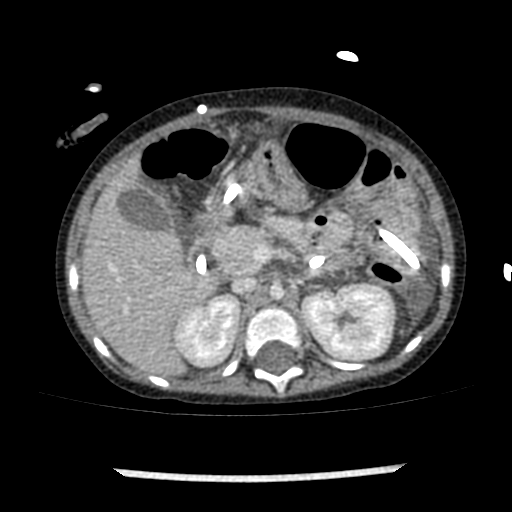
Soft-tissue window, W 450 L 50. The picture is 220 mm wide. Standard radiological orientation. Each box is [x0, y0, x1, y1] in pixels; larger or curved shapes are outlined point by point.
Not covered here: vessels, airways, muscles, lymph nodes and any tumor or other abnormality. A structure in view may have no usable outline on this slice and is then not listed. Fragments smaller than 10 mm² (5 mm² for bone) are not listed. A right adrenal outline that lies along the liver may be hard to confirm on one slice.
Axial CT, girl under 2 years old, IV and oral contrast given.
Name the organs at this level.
Liver, gallbladder, large intestine, right kidney, duodenum, stomach, pancreas, small intestine, spinal canal and left kidney.
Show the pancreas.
Outline 238,226 250,226 263,230 272,237 273,242 270,245 259,244 253,250 251,257 256,261 262,261 261,268 258,271 234,277 230,273 229,263 230,234 231,231; about 2.9 cm² on this slice.
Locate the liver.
Outline 136,149 139,156 134,186 122,190 114,200 118,216 139,230 176,237 185,267 195,276 214,274 218,281 214,293 185,308 177,318 172,342 188,367 187,374 182,377 155,375 124,359 94,325 84,297 83,254 90,217 104,190; about 27.6 cm² on this slice.
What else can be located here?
Gallbladder: outline 134,189 141,189 150,192 160,200 173,225 173,233 142,229 131,225 120,216 115,204 118,196 124,191; about 3.3 cm² on this slice
Large intestine: outline 190,126 224,134 233,147 229,157 206,179 198,183 181,181 157,183 145,178 139,167 142,147 167,132; outline 309,120 347,128 367,143 366,154 358,173 340,191 324,191 306,183 282,149 282,139 286,131 294,123; outline 375,257 384,258 394,262 405,270 407,275 407,281 405,288 402,291 395,290 379,283 372,279 366,273 368,265 371,260; about 17.9 cm² on this slice
Right kidney: outline 226,293 233,294 239,303 239,318 233,345 221,362 208,367 197,367 178,351 174,343 178,321 188,308; about 6.7 cm² on this slice
Duodenum: outline 199,213 210,214 231,221 228,236 228,272 230,279 226,283 221,284 215,272 197,275 187,266 186,261 193,243 194,218; about 4.4 cm² on this slice
Stomach: outline 264,139 277,140 289,165 305,186 309,194 305,208 299,212 285,212 272,201 257,198 250,208 238,209 233,219 211,213 210,208 223,179 236,165 253,153; about 8.4 cm² on this slice
Small intestine: outline 372,146 381,148 401,163 418,188 423,256 423,268 418,276 408,274 401,264 380,255 374,255 356,267 314,269 303,261 289,241 246,219 244,214 260,199 270,202 284,214 298,214 306,218 321,202 341,194 355,181; about 22.1 cm² on this slice
Spinal canal: outline 271,341 280,341 287,344 293,353 294,358 292,363 287,368 279,372 272,372 263,369 257,362 256,356 258,351 262,346
Left kidney: outline 356,283 371,284 389,292 394,305 391,338 385,351 372,358 339,359 329,354 310,331 302,314 302,303 306,296 337,291; about 10.5 cm² on this slice
Skeleton: [70, 267, 77, 287]; [95, 340, 107, 354]; [150, 376, 167, 385]; [225, 362, 235, 374]; outline 268,309 282,310 295,321 297,325 297,335 300,340 299,346 293,347 283,341 273,339 265,342 255,354 251,356 248,353 246,346 249,324 257,314; [255, 367, 302, 391]; [336, 363, 361, 369]; [407, 338, 419, 349]; [442, 266, 449, 285]
Outer skin contour: outline 270,88 313,90 354,102 405,133 433,163 453,197 465,242 465,277 453,322 438,347 409,374 389,385 336,397 279,403 192,403 175,398 145,397 124,389 107,378 84,352 70,331 60,306 56,287 56,246 72,195 103,148 136,121 196,95